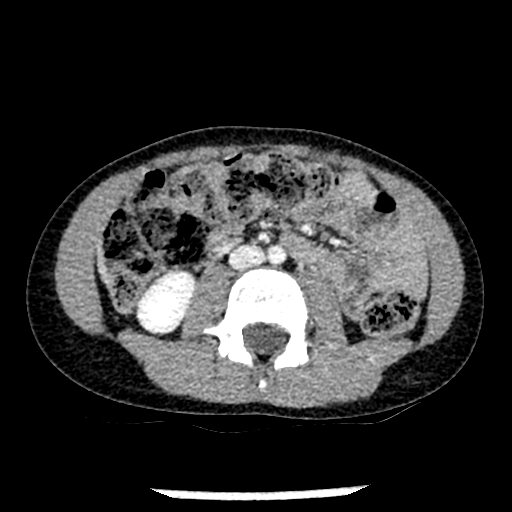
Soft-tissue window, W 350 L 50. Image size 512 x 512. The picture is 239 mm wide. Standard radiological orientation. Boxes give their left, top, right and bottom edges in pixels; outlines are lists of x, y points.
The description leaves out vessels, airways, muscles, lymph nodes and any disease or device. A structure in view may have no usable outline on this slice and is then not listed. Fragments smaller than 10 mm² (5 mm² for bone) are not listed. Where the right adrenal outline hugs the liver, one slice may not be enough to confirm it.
Axial CT, boy aged 7, IV contrast given.
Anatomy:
[{"structure": "liver", "location": ["outline (99, 239) (101, 241) (101, 259) (105, 269) (107, 282) (111, 290) (111, 295) (98, 272) (96, 264) (96, 251)"]},
{"structure": "small bowel", "location": ["outline (188, 164) (191, 164) (189, 169) (176, 182) (174, 189) (187, 200) (201, 194) (203, 217) (187, 208) (184, 208) (176, 213) (174, 211) (169, 196) (169, 175)", "outline (248, 217) (252, 217) (253, 219) (244, 226) (244, 233) (241, 236) (232, 239) (210, 257) (206, 257) (210, 236) (217, 227) (212, 222) (215, 224) (226, 224) (235, 220)", "outline (343, 170) (365, 172) (376, 189) (383, 188) (398, 201) (423, 240) (427, 260) (427, 289) (422, 299) (399, 287) (381, 287) (366, 299) (358, 322) (342, 310) (326, 270) (314, 263) (296, 260) (279, 239) (281, 233) (292, 232) (327, 250) (350, 250) (356, 246) (349, 238) (319, 221) (296, 224) (290, 219) (303, 202) (324, 198) (334, 191) (343, 180)"]},
{"structure": "large bowel", "location": ["outline (151, 168) (165, 172) (167, 197) (175, 214) (185, 210) (215, 227) (207, 239) (202, 263) (159, 274) (144, 289) (133, 311) (120, 313) (112, 304) (114, 293) (103, 258) (102, 230) (116, 207)", "outline (267, 150) (277, 150) (305, 162) (327, 164) (340, 174) (341, 181) (325, 195) (302, 200) (287, 216) (278, 220) (253, 214) (226, 222) (212, 221) (204, 213) (202, 193) (185, 197) (176, 189) (197, 161) (243, 151) (257, 154)", "left=361, top=289, right=421, bottom=338"]},
{"structure": "right kidney", "location": ["outline (174, 270) (189, 272) (194, 276) (195, 280) (189, 303) (176, 327) (167, 332) (152, 333) (138, 322) (136, 314) (138, 303) (154, 280)"]},
{"structure": "bone", "location": ["outline (257, 269) (287, 274) (302, 293) (307, 316) (303, 340) (308, 358) (302, 364) (275, 368) (275, 360) (285, 351) (291, 337) (278, 323) (255, 321) (242, 328) (243, 346) (251, 356) (250, 365) (231, 360) (226, 354) (221, 356) (218, 350) (220, 339) (204, 331) (217, 326) (224, 319) (230, 292) (236, 281) (245, 273)", "left=260, top=381, right=265, bottom=388"]},
{"structure": "body surface (skin)", "location": ["outline (216, 126) (300, 128) (339, 136) (410, 168) (447, 199) (469, 232) (483, 279) (483, 312) (477, 339) (465, 363) (449, 381) (414, 404) (362, 417) (287, 419) (261, 415) (190, 415) (143, 409) (105, 398) (71, 380) (48, 359) (30, 325) (26, 286) (35, 247) (56, 209) (82, 181) (110, 162) (164, 138)"]}]